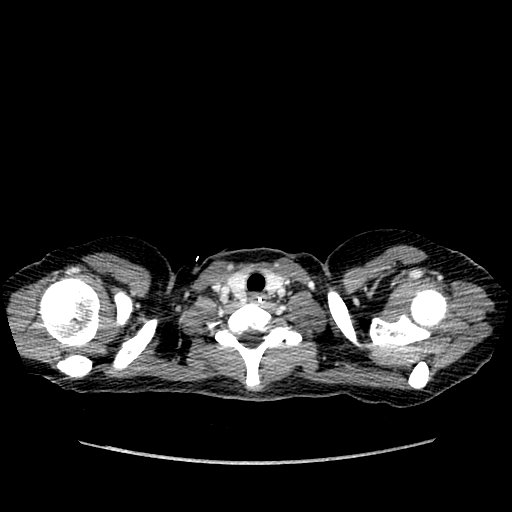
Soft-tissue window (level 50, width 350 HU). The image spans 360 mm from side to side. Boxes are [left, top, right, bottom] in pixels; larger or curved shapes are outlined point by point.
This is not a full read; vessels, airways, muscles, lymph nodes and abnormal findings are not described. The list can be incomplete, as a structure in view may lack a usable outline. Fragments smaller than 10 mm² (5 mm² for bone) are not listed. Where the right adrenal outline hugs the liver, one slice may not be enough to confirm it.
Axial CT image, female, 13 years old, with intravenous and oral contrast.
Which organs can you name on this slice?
Spinal canal and esophagus.
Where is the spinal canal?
At [240, 330, 261, 346].
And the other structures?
- Esophagus: [249, 293, 269, 304]
- Skeleton: outline 70,278 78,279 87,284 95,292 99,301 98,326 95,334 87,342 80,345 62,343 45,326 40,325 44,323 40,313 40,303 46,290 51,285; [57, 356, 91, 376]; outline 150,320 155,320 155,327 153,334 145,347 137,357 125,367 117,368 114,365 116,356 123,347 124,343 134,337 145,323; [115, 292, 132, 323]; outline 278,327 287,327 289,331 299,334 301,336 301,340 297,344 292,345 287,344 287,340 284,338 281,341 281,345 267,347 261,355 262,356 258,364 259,382 253,386 249,386 246,383 247,369 240,353 232,347 224,347 216,340 215,335 219,331 226,330 233,335 245,348 253,350 265,340 265,337 272,330; [228, 303, 270, 333]; outline 331,292 336,293 345,304 354,331 354,340 350,339 344,334 332,317 328,302 328,295; [370, 315, 429, 347]; [408, 361, 428, 387]; [411, 290, 445, 325]
- Outer skin contour: outline 379,229 413,232 464,254 484,268 507,297 497,338 485,363 468,378 412,407 369,403 346,395 249,401 169,391 72,391 28,369 16,345 2,298 4,283 25,266 54,250 109,236 143,240 155,247 172,265 180,267 218,252 246,248 272,248 323,257 347,239